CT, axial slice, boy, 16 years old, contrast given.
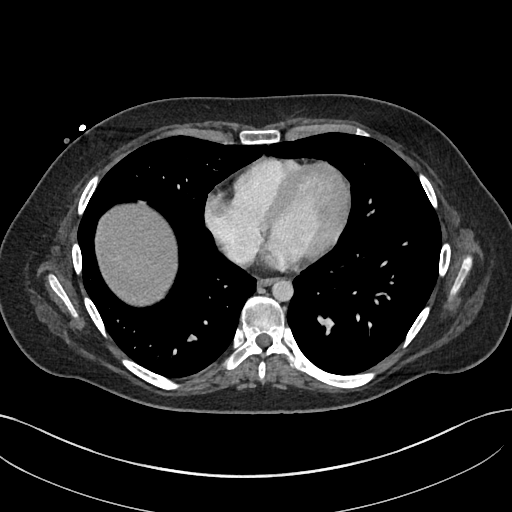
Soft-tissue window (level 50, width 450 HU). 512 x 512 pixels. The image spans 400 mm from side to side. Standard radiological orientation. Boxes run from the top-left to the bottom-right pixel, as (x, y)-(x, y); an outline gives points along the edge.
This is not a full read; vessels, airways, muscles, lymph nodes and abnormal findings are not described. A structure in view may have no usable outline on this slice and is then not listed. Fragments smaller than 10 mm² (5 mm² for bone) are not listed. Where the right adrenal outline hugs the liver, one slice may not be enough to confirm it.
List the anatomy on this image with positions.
Spinal canal: (257, 334)-(271, 346). The right lung is at outline (173, 136) (189, 136) (224, 146) (265, 147) (256, 159) (216, 183) (207, 193) (203, 206) (203, 224) (217, 251) (255, 280) (255, 290) (241, 307) (229, 344) (208, 365) (180, 377) (169, 377) (141, 365) (114, 340) (84, 286) (82, 250) (78, 242) (78, 227) (102, 179) (135, 150) with a hole (136, 199) (146, 200) (170, 222) (180, 249) (180, 267) (174, 285) (164, 300) (149, 308) (132, 308) (118, 300) (101, 278) (93, 252) (93, 234) (100, 215) (118, 201) with a hole (191, 333) (198, 339) (186, 342) (185, 340) with a hole (175, 347) (178, 352) (173, 356) (171, 351). Left lung: outline (329, 132) (372, 138) (397, 155) (417, 177) (437, 216) (441, 233) (435, 283) (405, 336) (375, 364) (344, 375) (326, 371) (303, 353) (288, 324) (288, 307) (294, 295) (294, 279) (334, 248) (348, 223) (352, 208) (350, 182) (326, 159) (277, 157) (262, 151) (264, 145) (293, 142) with a hole (374, 207) (376, 210) (367, 216) (366, 213) with a hole (378, 291) (386, 291) (391, 298) (387, 300) (379, 296) (380, 304) (377, 306) (373, 295) with a hole (319, 313) (324, 317) (328, 315) (336, 324) (328, 336) (315, 319). The heart is at outline (263, 156) (322, 160) (337, 169) (349, 184) (349, 211) (335, 244) (299, 271) (259, 271) (233, 262) (219, 250) (205, 222) (209, 193). Esophagus at (260, 277)-(287, 286). The liver is at outline (132, 203) (150, 207) (167, 223) (177, 251) (177, 269) (169, 288) (159, 300) (143, 306) (124, 301) (109, 287) (100, 270) (95, 247) (99, 221) (112, 208). Skeleton at outline (52, 276) (55, 277) (57, 280) (76, 315) (73, 314) (63, 299) (51, 286) (50, 280) (53, 279); outline (75, 244) (78, 246) (81, 255) (81, 268) (79, 272) (77, 272) (74, 268) (72, 260) (72, 248); outline (95, 177) (97, 178) (95, 187) (84, 209) (81, 213) (79, 213) (78, 204) (82, 193) (88, 183); outline (86, 298) (92, 302) (99, 314) (103, 324) (105, 335) (100, 331) (89, 314) (84, 302); outline (124, 360) (133, 362) (155, 374) (162, 376) (177, 386) (172, 389) (165, 389) (154, 385) (128, 369) (123, 363); outline (254, 297) (270, 298) (278, 304) (283, 311) (283, 327) (289, 329) (301, 353) (317, 368) (339, 376) (372, 374) (372, 377) (364, 384) (350, 388) (327, 384) (297, 368) (287, 354) (275, 352) (267, 354) (273, 340) (268, 333) (262, 330) (255, 337) (255, 343) (261, 351) (250, 354) (235, 367) (228, 369) (227, 361) (237, 349) (234, 346) (236, 331) (243, 331) (244, 307); outline (266, 130) (276, 130) (279, 133) (279, 138) (276, 141) (262, 143) (245, 143) (242, 140) (241, 133) (243, 132); (258, 362)-(265, 378); (357, 129)-(367, 135); outline (425, 308) (429, 309) (427, 317) (415, 335) (404, 346) (409, 330) (420, 313); outline (421, 176) (423, 176) (429, 182) (433, 189) (436, 202) (435, 206) (432, 204) (422, 185) (420, 179); outline (445, 244) (449, 246) (450, 258) (447, 269) (442, 275) (439, 271) (440, 253); outline (467, 258) (470, 259) (467, 274) (456, 290) (453, 291) (452, 289) (455, 285) (455, 280) (458, 275) (458, 272). Outer skin contour: outline (297, 94) (350, 94) (389, 102) (414, 112) (453, 143) (510, 217) (510, 326) (482, 361) (455, 373) (422, 375) (374, 399) (340, 409) (310, 413) (197, 413) (143, 405) (81, 379) (50, 373) (26, 356) (1, 320) (1, 238) (44, 173) (69, 143) (119, 112) (156, 100).